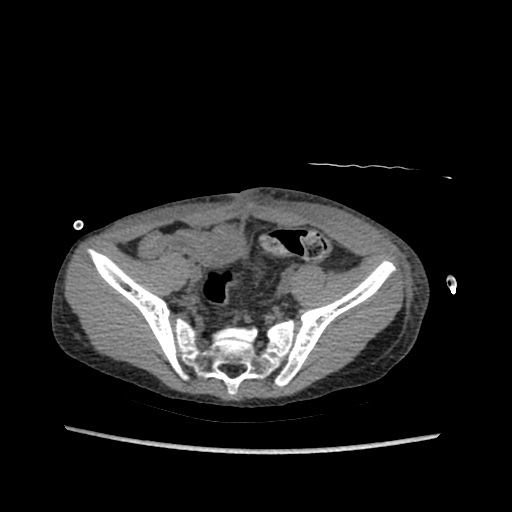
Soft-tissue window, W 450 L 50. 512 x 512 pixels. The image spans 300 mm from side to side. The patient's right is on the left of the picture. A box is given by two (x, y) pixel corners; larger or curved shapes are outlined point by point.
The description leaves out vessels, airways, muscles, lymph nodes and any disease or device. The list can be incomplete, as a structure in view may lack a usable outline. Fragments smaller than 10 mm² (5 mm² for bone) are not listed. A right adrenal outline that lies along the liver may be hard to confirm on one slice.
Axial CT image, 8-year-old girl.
On this slice:
| Organ or tissue | Where |
|---|---|
| Small intestine | outline (228, 222) (240, 226) (249, 244) (249, 249) (243, 256) (226, 265) (206, 267) (176, 249) (164, 250) (157, 258) (138, 256) (142, 239) (154, 230) (159, 230) (164, 234) (169, 234) (178, 228) (208, 231) (217, 224) |
| Large intestine | (201, 268)-(241, 305); outline (308, 226) (320, 230) (331, 241) (333, 247) (327, 258) (319, 262) (311, 262) (294, 255) (279, 255) (273, 259) (270, 269) (260, 277) (256, 277) (247, 267) (261, 233) (278, 227) |
| Skeleton | outline (89, 250) (104, 255) (138, 285) (165, 303) (169, 312) (167, 317) (173, 337) (175, 357) (182, 373) (186, 376) (185, 378) (174, 368) (164, 353) (140, 310) (101, 276); outline (179, 319) (193, 332) (193, 341) (197, 350) (209, 349) (216, 334) (234, 328) (256, 330) (255, 336) (248, 343) (258, 355) (260, 352) (265, 353) (270, 343) (268, 331) (277, 324) (289, 321) (293, 323) (291, 344) (279, 358) (277, 365) (270, 369) (268, 375) (261, 379) (244, 378) (238, 384) (237, 392) (229, 393) (228, 385) (223, 379) (197, 373) (183, 360) (176, 331) with a hole (219, 363) (245, 363) (248, 368) (237, 378) (231, 379) (215, 367); outline (384, 261) (390, 262) (394, 269) (381, 285) (369, 297) (338, 314) (324, 328) (294, 375) (285, 384) (277, 384) (276, 379) (288, 363) (296, 336) (302, 326) (301, 316) (309, 310) (326, 306) (341, 299) (355, 289) |
| Outer skin contour | outline (262, 186) (307, 192) (352, 208) (393, 232) (417, 255) (429, 282) (429, 300) (411, 348) (388, 371) (369, 383) (313, 399) (273, 407) (227, 407) (159, 395) (97, 371) (71, 357) (60, 346) (52, 329) (54, 285) (66, 255) (83, 232) (170, 202) |